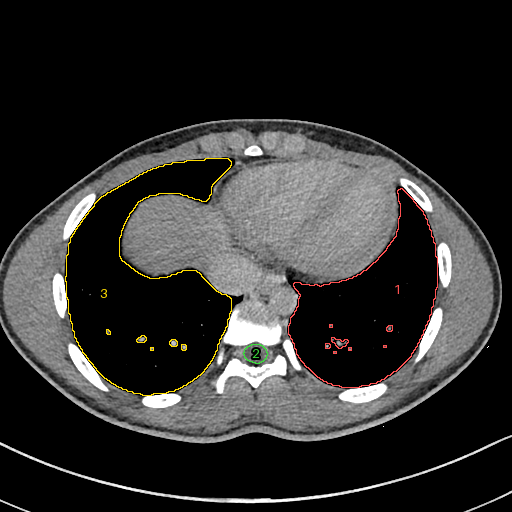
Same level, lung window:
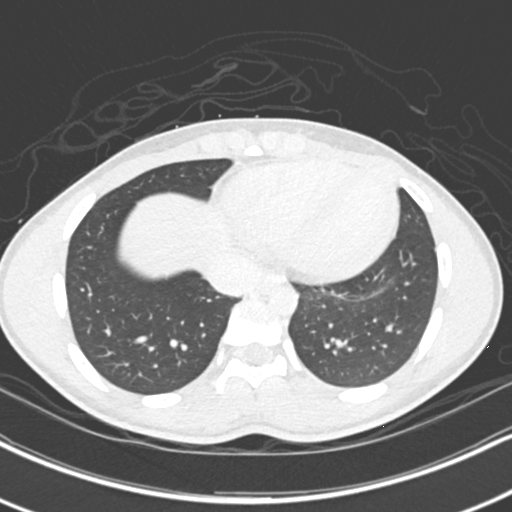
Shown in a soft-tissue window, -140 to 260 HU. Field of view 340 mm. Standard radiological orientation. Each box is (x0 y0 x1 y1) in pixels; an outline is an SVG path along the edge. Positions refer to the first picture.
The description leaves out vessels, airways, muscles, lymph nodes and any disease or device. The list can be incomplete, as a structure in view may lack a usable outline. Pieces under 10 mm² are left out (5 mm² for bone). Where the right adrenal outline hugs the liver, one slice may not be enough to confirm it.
Axial CT, 15 y, boy, contrast given.
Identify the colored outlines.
1: left lung
2: spinal canal
3: right lung
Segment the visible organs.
The right lung is at outline M205 158H228L231 161L230 167L212 185L209 198L201 201L179 193H159L139 201L121 231L119 255L136 271L150 278L196 270L217 291L231 298L227 326L212 360L192 381L166 393H133L104 378L74 337L66 297L68 243L94 203L107 192L152 168Z. The liver is at outline M172 195L215 207L225 223L231 248L207 273L194 266H185L169 273L151 275L138 269L124 255V230L136 208L146 200Z. Heart at outline M306 160H326L371 172L385 180L396 195V223L389 241L367 265L342 278L314 281L290 275L240 243L228 227L222 211V191L238 172L259 164Z. Spinal canal: (243 344 267 363). Esophagus: (258 271 275 294). Left lung at outline M400 188L423 211L435 243L437 287L429 320L411 356L396 371L369 385H332L304 365L288 334L290 317L300 295L293 283L320 286L351 278L365 270L396 235L400 215L397 190Z with a hole M332 337L348 341L339 348L331 340Z. Skeleton at (52 273 66 317); outline M90 194H93L95 196L92 204L71 233L65 239L63 237V229L69 215L78 203Z; outline M70 344H73L81 352L94 369L101 382L107 388L106 391L95 386L76 367L68 351V346Z; (142 394 180 408); outline M279 355L284 358L286 363V371L283 375L274 374L268 376L264 378L257 387H254L241 376L232 375L226 378L223 386V391L221 393L217 391L216 382L223 373L228 363L234 358L248 366L261 367L266 363H272Z; outline M236 309L239 311L237 314V317L239 319L240 318L254 324L265 325L268 327L277 324L279 325L281 328L279 340L276 343L270 345H265L258 341H252L245 345H235L232 343L225 342L223 339L228 330L231 316Z; (244 146 261 155); (283 340 300 369); (339 384 386 403); outline M402 178L413 182L427 196L432 207L430 211L424 209L401 184L400 180Z; outline M438 308L442 312V320L438 332L427 351L416 361V358L419 353L420 343L424 333L428 327L434 311Z; (437 243 451 286). The outer skin contour is at outline M240 118L303 120L375 140L439 184L466 211L487 239L501 281V304L495 326L484 346L460 373L411 409L373 427L317 441H294L264 433H248L212 443L165 439L120 427L83 409L37 372L1 331V254L37 213L107 160L142 140L193 124Z.